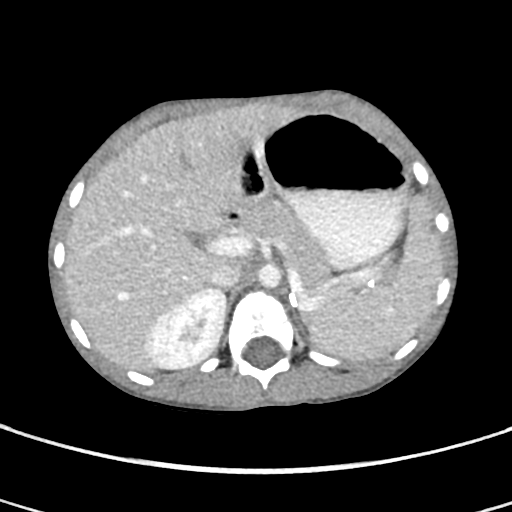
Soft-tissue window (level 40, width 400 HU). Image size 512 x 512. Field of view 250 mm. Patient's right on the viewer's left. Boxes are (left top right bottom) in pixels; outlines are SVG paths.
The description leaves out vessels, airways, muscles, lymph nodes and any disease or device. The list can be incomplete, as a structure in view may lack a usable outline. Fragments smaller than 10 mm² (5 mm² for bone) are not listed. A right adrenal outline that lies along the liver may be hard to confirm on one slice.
Axial CT, boy aged 5, contrast given.
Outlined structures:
- Spinal canal: (246 336 280 369)
- Liver: outline M258 103L288 105L303 111L270 127L240 152L236 186L245 203L226 211L224 219L230 225L228 229L217 235L197 228L181 232L198 251L225 256L226 261L205 284L151 321L143 347L153 369L139 371L119 365L92 343L72 309L64 284L68 233L88 183L121 149L148 130L197 113Z
- Gallbladder: (183 230 209 252)
- Spleen: outline M419 193L426 194L436 203L434 221L446 261L433 309L409 339L386 355L352 360L323 353L310 343L309 332L300 313L318 310L326 295L335 288L362 290L388 286L395 281L406 246L410 202Z
- Stomach: outline M313 111L336 112L373 130L402 159L412 180L407 223L397 240L375 260L339 272L329 267L312 234L282 199L273 194L246 199L238 185L240 157L249 145L286 120Z
- Pancreas: outline M263 196H275L283 201L311 235L331 272V276L326 281L312 289H304L295 257L283 239L275 235L259 237L244 231L240 211L252 201Z
- Duodenum: (226 209 241 223)
- Right kidney: outline M204 286L219 288L225 294L221 332L213 352L204 361L188 367L165 369L154 365L145 350V339L152 322L193 291Z
- Skeleton: (54 243 64 267); (69 182 83 207); (71 319 89 347); (128 371 153 385); (201 358 218 372); outline M254 292H263L279 302L292 328L291 347L288 350L269 335H257L250 338L240 352V357L244 361L261 370L287 358L288 368L275 373L265 388L257 378L240 373L229 343V330L236 307L243 298Z; (310 351 338 366); (395 340 416 359); (413 162 427 183); (436 213 448 231); (437 279 449 303)
- Outer skin contour: outline M312 90H339L376 106L403 131L435 173L451 209L459 250L455 294L439 334L412 365L382 387L365 395L329 403L215 411L167 405L121 391L95 371L76 350L64 330L52 296L48 242L56 211L70 181L119 126L156 104L184 98L261 97Z